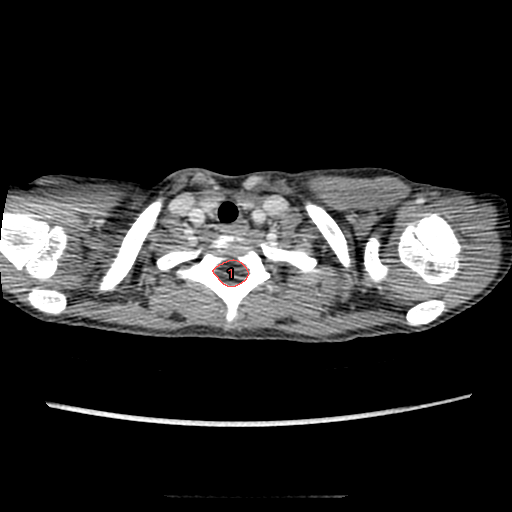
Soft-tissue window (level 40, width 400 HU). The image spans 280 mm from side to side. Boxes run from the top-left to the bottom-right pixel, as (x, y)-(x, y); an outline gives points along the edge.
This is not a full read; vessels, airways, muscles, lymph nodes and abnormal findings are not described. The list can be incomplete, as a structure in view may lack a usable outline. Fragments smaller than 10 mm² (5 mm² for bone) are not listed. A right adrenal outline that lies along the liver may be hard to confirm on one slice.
Axial CT image, 8-year-old male, with intravenous and oral contrast.
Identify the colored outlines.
1: vertebral canal
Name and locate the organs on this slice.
- Vertebral canal: outline (233, 259) (241, 262) (246, 267) (248, 275) (246, 279) (241, 283) (235, 286) (227, 286) (218, 279) (212, 270) (219, 264)
- Esophagus: (217, 224)-(238, 233)
- Bone: outline (6, 213) (39, 213) (41, 220) (47, 224) (50, 230) (56, 226) (62, 229) (65, 235) (65, 246) (56, 260) (57, 265) (54, 272) (49, 277) (40, 279) (32, 276) (25, 265) (18, 269) (1, 252) (2, 221); outline (34, 289) (55, 291) (62, 294) (65, 299) (64, 308) (57, 313) (54, 313) (44, 311) (38, 307) (35, 307) (28, 299) (29, 295); outline (157, 202) (159, 203) (159, 208) (155, 221) (152, 228) (144, 238) (131, 267) (113, 288) (103, 289) (101, 287) (102, 282) (117, 257) (126, 234) (139, 216) (152, 204); outline (198, 250) (199, 252) (195, 257) (182, 261) (166, 270) (160, 269) (158, 267) (158, 260) (172, 251) (194, 252); outline (251, 251) (260, 258) (264, 270) (269, 277) (251, 289) (240, 300) (235, 315) (229, 321) (226, 317) (229, 309) (221, 297) (201, 282) (181, 277) (181, 274) (178, 273) (180, 270) (186, 270) (198, 264) (206, 254) (211, 254) (221, 258) (214, 266) (214, 274) (223, 283) (229, 286) (236, 285) (241, 283) (250, 273) (249, 269) (239, 258) (247, 255); (215, 236)-(233, 247); outline (271, 242) (275, 242) (274, 246) (283, 250) (303, 252) (309, 258) (315, 260) (316, 264) (313, 269) (318, 271) (303, 271) (296, 265) (288, 261) (269, 259) (262, 250) (261, 244) (265, 244) (268, 246); outline (311, 205) (323, 210) (340, 229) (346, 242) (348, 257) (347, 264) (344, 264) (340, 260) (328, 241) (312, 220) (308, 213) (308, 206); outline (371, 238) (374, 238) (378, 242) (378, 258) (380, 263) (387, 269) (386, 273) (380, 279) (377, 280) (372, 279) (370, 273) (365, 268) (366, 267) (364, 263) (366, 245); outline (426, 214) (438, 215) (452, 230) (456, 242) (460, 246) (459, 251) (454, 256) (457, 258) (457, 270) (447, 281) (441, 283) (427, 282) (400, 260) (398, 251) (401, 236) (406, 228) (411, 225) (415, 229) (420, 220) (429, 216); outline (432, 300) (440, 301) (443, 303) (444, 306) (437, 316) (426, 323) (412, 324) (408, 321) (406, 316) (412, 308) (418, 304)
- Body surface (skin): outline (352, 167) (382, 168) (427, 184) (497, 196) (510, 213) (510, 273) (481, 300) (434, 327) (412, 333) (338, 342) (135, 335) (38, 319) (1, 294) (1, 209) (15, 188) (37, 178) (67, 174) (152, 183) (186, 168) (243, 174)